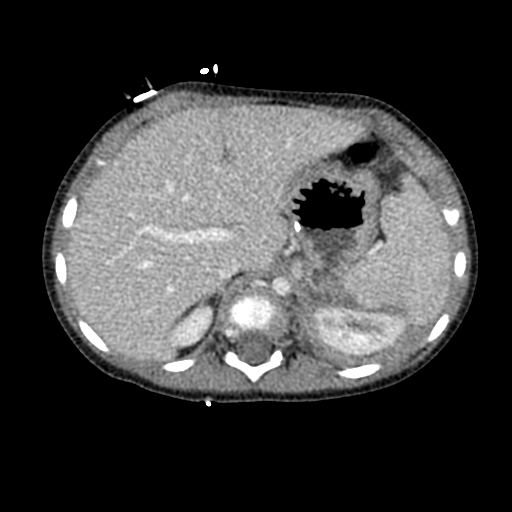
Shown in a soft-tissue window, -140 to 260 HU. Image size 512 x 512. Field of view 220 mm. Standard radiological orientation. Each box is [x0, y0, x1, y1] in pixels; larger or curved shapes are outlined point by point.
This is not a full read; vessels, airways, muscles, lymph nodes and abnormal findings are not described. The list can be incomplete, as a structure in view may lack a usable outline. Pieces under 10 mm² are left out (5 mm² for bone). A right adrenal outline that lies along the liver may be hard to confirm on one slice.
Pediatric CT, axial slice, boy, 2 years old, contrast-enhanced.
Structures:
Liver at outline 240,105 285,105 321,110 359,122 368,131 342,149 309,160 291,175 282,202 287,233 285,243 265,269 241,271 222,278 174,320 167,332 167,343 177,352 173,360 139,361 124,357 110,348 84,318 76,306 70,286 68,245 84,193 118,149 146,125 197,106. The right kidney is at outline 203,304 209,305 213,311 211,324 205,334 198,341 186,347 171,347 168,340 168,335 171,329 197,306. Right adrenal gland: outline 227,278 230,279 220,297 215,292 205,302 200,303 201,299 209,291 221,281. Spinal canal: outline 251,331 260,332 264,334 269,342 269,352 262,361 250,362 241,358 238,355 236,348 238,339 244,333. The stomach is at outline 321,158 349,170 372,173 378,183 379,211 375,235 368,248 324,292 315,294 307,288 304,280 288,229 285,199 294,175. Left kidney at outline 321,304 348,309 392,312 399,315 405,321 406,326 396,342 383,350 366,355 342,353 324,344 317,333 313,313 314,309. Spleen: outline 401,170 412,173 434,200 451,246 452,278 447,300 439,315 424,326 411,325 403,312 394,306 364,307 338,284 340,277 378,240 386,240 380,226 382,196 401,189 398,180. Large intestine: outline 369,138 375,138 379,140 381,143 381,154 379,159 375,164 370,166 354,166 348,160 345,154 345,150 351,145. Skeleton: [56, 253, 66, 283]; [62, 198, 76, 227]; [79, 321, 107, 351]; [164, 359, 193, 371]; outline 278,350 281,353 282,357 279,364 275,367 264,371 254,381 242,370 230,365 225,360 226,355 229,352 231,352 240,361 252,367 255,367 268,362 271,356; outline 247,297 257,297 258,300 266,300 269,303 269,305 272,306 272,313 268,320 261,327 242,327 231,319 232,307 238,301 241,301; [339, 364, 379, 378]; [428, 314, 448, 340]; [443, 209, 458, 225]; [454, 252, 465, 276]. Outer skin contour: outline 188,81 372,97 403,113 436,144 453,168 467,197 475,225 478,269 473,296 461,323 429,362 395,384 348,397 299,402 212,403 169,397 122,381 100,370 80,352 58,321 44,282 42,243 52,201 74,159 105,122 126,107 130,110 139,108 141,104 135,103 154,95 155,91.